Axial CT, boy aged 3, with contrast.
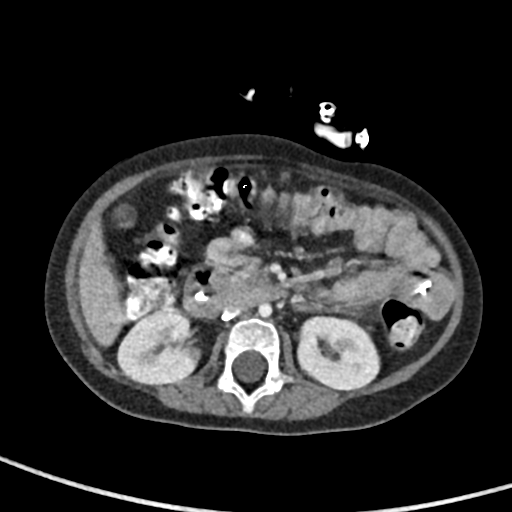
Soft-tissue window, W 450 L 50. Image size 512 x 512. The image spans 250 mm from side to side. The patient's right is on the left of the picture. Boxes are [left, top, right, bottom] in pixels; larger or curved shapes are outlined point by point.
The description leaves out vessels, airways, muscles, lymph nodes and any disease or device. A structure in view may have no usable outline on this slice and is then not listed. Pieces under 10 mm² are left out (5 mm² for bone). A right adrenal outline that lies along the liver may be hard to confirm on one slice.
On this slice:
| Structure | Location |
|---|---|
| Liver | outline 98,217 103,221 105,239 115,261 123,300 121,329 112,343 107,346 99,343 91,332 82,311 79,291 84,251 92,226 |
| Gallbladder | [110, 203, 137, 228] |
| Right kidney | outline 159,311 178,314 189,322 188,334 174,343 175,350 194,347 201,352 195,367 185,377 161,384 142,383 128,377 122,371 117,360 118,348 128,332 140,320 |
| Large intestine | outline 204,166 235,168 268,186 291,192 319,184 334,186 358,206 359,218 352,229 341,229 327,235 292,233 267,228 256,222 194,223 185,233 181,250 181,310 155,310 128,324 125,322 120,261 162,216 167,200 167,181 184,170; [379, 297, 425, 349] |
| Duodenum | outline 196,265 220,268 227,273 232,282 267,285 273,291 271,299 247,308 226,305 213,320 192,317 183,307 183,294 188,276 |
| Small intestine | [205, 226, 271, 285]; outline 375,203 415,213 418,227 439,248 441,258 438,265 453,275 455,301 452,307 437,322 428,317 423,306 396,295 386,295 370,312 362,315 295,313 290,304 295,293 311,288 330,288 342,275 389,268 396,263 390,255 361,253 354,245 353,237 362,216 362,205 |
| Spinal canal | [233, 350, 266, 382] |
| Left kidney | outline 317,317 350,321 367,334 379,359 377,374 369,383 353,390 335,389 312,378 301,368 297,356 301,329 307,320 |
| Skeleton | outline 253,318 270,323 273,326 278,340 278,371 290,376 291,380 284,382 279,390 259,397 254,402 251,410 246,411 241,400 233,392 224,391 219,388 218,384 224,373 227,357 226,348 232,329 239,322 with a hole 247,349 259,351 268,361 268,372 264,383 249,394 233,380 231,373 233,359 |
| Outer skin contour | outline 225,133 267,134 293,141 338,161 383,165 412,179 439,201 473,252 482,288 477,340 466,363 449,383 402,414 371,427 305,435 271,435 200,429 135,417 106,403 80,380 54,344 44,306 50,253 68,212 102,173 125,157 163,142 |